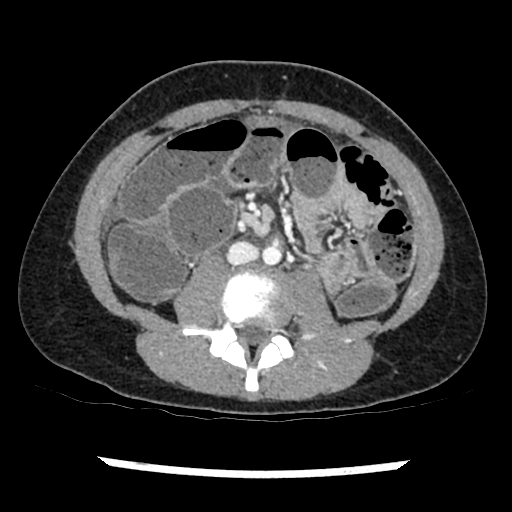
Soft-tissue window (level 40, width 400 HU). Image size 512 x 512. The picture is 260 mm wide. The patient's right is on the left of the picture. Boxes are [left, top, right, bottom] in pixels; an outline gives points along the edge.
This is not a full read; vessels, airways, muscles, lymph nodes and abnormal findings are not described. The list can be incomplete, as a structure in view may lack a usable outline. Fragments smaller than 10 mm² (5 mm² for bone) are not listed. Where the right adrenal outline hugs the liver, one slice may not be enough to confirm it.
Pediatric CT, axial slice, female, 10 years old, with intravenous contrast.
Anatomy:
Small intestine: outline 225,118 237,118 251,130 258,127 289,129 311,126 338,145 352,144 374,156 390,176 394,200 413,224 416,252 409,276 402,281 376,276 348,277 331,298 316,260 308,254 299,232 290,205 292,183 281,166 270,185 238,189 227,196 235,208 235,229 221,247 210,253 188,255 159,226 126,219 118,208 116,195 128,173 172,136 with a hole 341,206 348,209 357,228 362,228 372,218 375,224 368,231 366,241 348,237 343,250 329,253 317,238 317,218 322,212
Large intestine: outline 123,222 156,226 178,248 187,265 187,276 174,295 158,302 143,301 130,295 116,281 106,260 106,242 110,231; [244, 115, 285, 128]; [335, 279, 395, 317]
Bones: outline 246,273 266,278 272,283 272,290 267,296 267,303 261,314 230,323 236,340 243,349 246,366 255,368 258,365 262,351 275,336 286,339 292,350 289,357 257,371 257,388 253,391 246,387 247,370 212,354 211,339 207,335 184,333 184,330 190,327 209,331 223,328 229,322 222,304 226,287 232,278
Skin surface: outline 214,60 294,62 348,78 393,110 442,166 456,188 475,231 487,293 479,339 464,364 443,383 411,397 360,409 291,415 235,415 169,407 123,397 56,365 33,344 19,311 19,272 36,218 58,178 91,134 134,92 172,70